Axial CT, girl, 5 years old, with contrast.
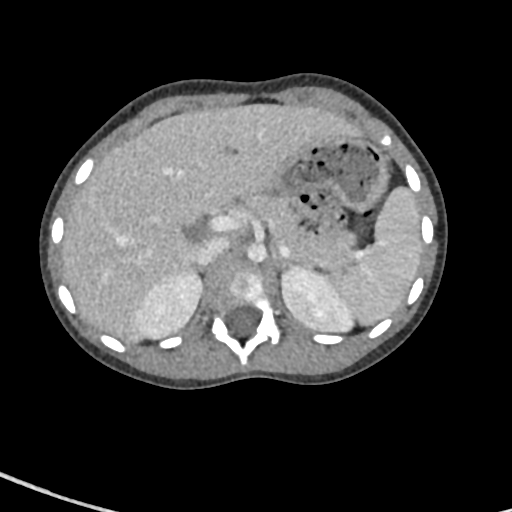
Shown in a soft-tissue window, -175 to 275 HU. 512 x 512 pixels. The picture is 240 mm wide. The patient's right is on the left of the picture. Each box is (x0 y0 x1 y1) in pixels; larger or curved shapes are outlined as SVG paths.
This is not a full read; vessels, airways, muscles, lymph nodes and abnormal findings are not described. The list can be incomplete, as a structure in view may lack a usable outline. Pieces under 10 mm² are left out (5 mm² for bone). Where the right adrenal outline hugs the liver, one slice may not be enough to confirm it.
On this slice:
Spinal canal: (225 306 262 337). Liver: outline M284 104H305L328 110L353 122L363 134L327 136L313 141L292 154L258 191L182 223L177 230L182 239L195 249L194 265L162 278L144 293L133 313V323L141 338L139 342L122 341L87 323L62 279L63 242L74 200L103 159L134 135L172 116L228 106Z; 68.7 cm². Gallbladder: (180 223 208 245); 1.1 cm². The spleen is at outline M400 187L411 190L417 207L421 231L419 263L400 304L383 319L366 326L356 318L330 276L355 264L369 251L374 243L382 206L391 192Z; 15.1 cm². The stomach is at outline M332 138L366 140L384 156L388 182L372 206L366 209L350 207L330 189L321 185L306 187L291 194L277 190L274 181L293 157L316 142Z; 12.2 cm². Pancreas: outline M259 194L281 198L291 212L297 228L310 241L315 243H347L353 253V260L334 271H328L322 266L304 265L295 260L289 247L275 236L272 221L246 203L245 201L248 198Z; 6.5 cm². The small intestine is at outline M316 187L329 191L348 211V225L357 239L355 247H352L345 239L314 240L300 228L287 199L294 194Z; 5.7 cm². Large intestine at (354 209 375 241); 1.2 cm². Right kidney at outline M190 273L199 277L202 289L195 310L188 322L167 337L160 339L144 337L136 326V314L146 295L164 280Z; 6.8 cm². Left kidney: outline M295 267L310 270L334 287L351 313L353 318L351 329L342 332L317 331L304 325L291 313L282 297L281 277L286 270Z; 7.2 cm². Bones: (52 219 63 241); (58 287 74 311); (76 160 92 182); (102 336 123 351); (162 337 180 347); outline M251 277L257 279L261 286L260 296L267 301L271 309L273 321L278 332V338L275 342L269 338L260 342L248 354L243 362L227 344L217 338L213 331V325L215 320L219 319L225 326L228 335L242 347L256 334L263 313L254 301L249 299L246 295L250 288Z; (315 334 339 343); (370 320 390 337); (406 167 419 190); (408 279 423 302); (422 217 433 242). Skin surface at outline M297 73L339 78L376 99L406 130L437 179L445 206L447 245L439 285L419 324L399 346L379 361L351 376L328 383L301 384L253 378L212 387L177 389L135 379L98 361L73 339L59 320L48 299L40 269L42 217L52 189L69 160L118 110L158 86L187 79L250 81Z.